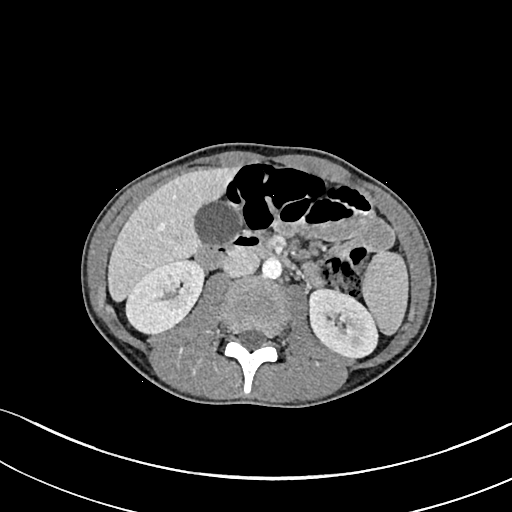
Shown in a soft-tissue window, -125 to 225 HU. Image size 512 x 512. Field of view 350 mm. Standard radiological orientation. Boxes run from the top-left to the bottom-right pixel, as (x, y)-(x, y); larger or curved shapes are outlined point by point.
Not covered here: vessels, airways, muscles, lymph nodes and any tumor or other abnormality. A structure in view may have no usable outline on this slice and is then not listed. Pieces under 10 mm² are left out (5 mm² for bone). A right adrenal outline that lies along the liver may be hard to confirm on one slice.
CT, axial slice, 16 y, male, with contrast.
Structures:
Liver at outline (231, 166) (239, 167) (221, 192) (215, 198) (201, 202) (192, 213) (191, 229) (199, 248) (188, 257) (152, 268) (133, 284) (121, 300) (115, 300) (108, 287) (109, 261) (120, 230) (136, 208) (157, 189) (184, 174). Right kidney: outline (181, 260) (192, 260) (203, 270) (201, 291) (193, 306) (176, 325) (167, 330) (155, 334) (137, 330) (128, 321) (125, 312) (126, 300) (131, 290) (153, 269). The gallbladder is at outline (212, 200) (223, 200) (228, 202) (237, 210) (241, 218) (241, 229) (239, 233) (233, 239) (224, 244) (206, 245) (201, 243) (193, 228) (192, 219) (195, 211) (202, 204). Duodenum at outline (242, 233) (259, 234) (263, 238) (265, 244) (270, 248) (269, 254) (262, 259) (251, 248) (232, 249) (225, 255) (222, 264) (219, 267) (209, 271) (206, 271) (195, 259) (194, 255) (203, 247) (222, 246) (228, 244). Large intestine: outline (251, 162) (291, 166) (315, 174) (326, 181) (325, 194) (318, 198) (307, 196) (285, 203) (267, 229) (252, 231) (245, 226) (239, 209) (223, 195) (236, 172) (244, 164); outline (356, 245) (364, 245) (369, 252) (369, 261) (365, 267) (360, 283) (361, 297) (359, 299) (343, 291) (328, 287) (322, 278) (320, 267) (321, 263) (326, 258) (333, 255) (345, 257) (348, 250). Spinal canal: outline (249, 329) (259, 330) (264, 335) (264, 343) (256, 349) (247, 349) (240, 344) (240, 334) (243, 331). Small intestine: outline (333, 184) (352, 186) (371, 202) (377, 214) (390, 225) (395, 234) (391, 247) (370, 251) (364, 244) (355, 244) (347, 249) (344, 256) (335, 253) (318, 259) (299, 235) (285, 237) (273, 228) (284, 205) (303, 198) (319, 199); outline (306, 260) (315, 261) (318, 264) (320, 276) (324, 284) (322, 287) (314, 287) (306, 279) (300, 267) (300, 263). Left kidney: outline (321, 288) (346, 294) (367, 309) (375, 324) (378, 337) (376, 346) (369, 354) (360, 358) (342, 355) (327, 347) (316, 336) (310, 325) (309, 298) (313, 291). The spleen is at outline (382, 251) (400, 255) (407, 274) (405, 310) (398, 327) (390, 334) (386, 334) (380, 329) (362, 292) (362, 282) (368, 265) (374, 256). The bones are at outline (230, 342) (238, 343) (250, 354) (257, 349) (268, 346) (274, 348) (276, 351) (277, 357) (274, 361) (264, 361) (257, 367) (252, 378) (250, 390) (247, 393) (244, 391) (244, 373) (241, 364) (236, 358) (225, 354) (226, 346). The skin surface is at outline (231, 142) (295, 146) (333, 154) (394, 192) (423, 229) (435, 265) (435, 299) (429, 322) (408, 354) (364, 387) (342, 397) (304, 407) (190, 401) (162, 389) (140, 374) (111, 346) (90, 319) (82, 294) (82, 253) (90, 229) (106, 204) (124, 186) (153, 168) (195, 150).